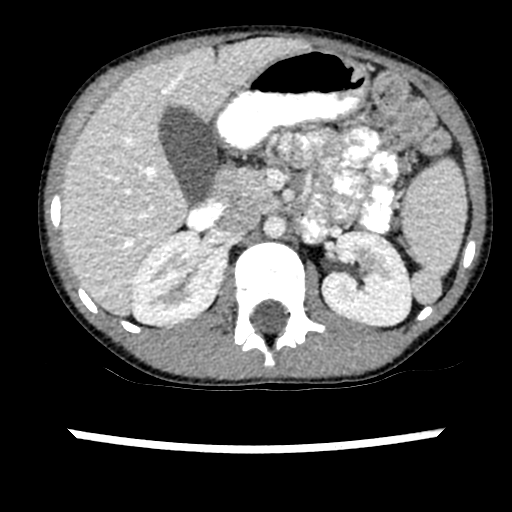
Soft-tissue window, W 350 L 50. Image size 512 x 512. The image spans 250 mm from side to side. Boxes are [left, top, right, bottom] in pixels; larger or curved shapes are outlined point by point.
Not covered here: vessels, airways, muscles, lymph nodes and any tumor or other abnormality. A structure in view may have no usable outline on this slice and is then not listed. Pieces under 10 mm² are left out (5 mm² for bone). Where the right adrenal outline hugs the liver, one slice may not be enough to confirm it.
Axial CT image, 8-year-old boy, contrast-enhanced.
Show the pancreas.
At [229, 167, 284, 215].
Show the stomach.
Outline 319,48 339,52 365,70 369,77 369,90 362,110 349,119 278,129 261,148 254,151 235,151 224,147 216,134 214,121 232,95 268,64.
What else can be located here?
- Vertebral canal: [251, 300, 285, 332]
- Liver: outline 259,37 301,40 310,47 263,65 239,85 209,119 187,105 167,104 162,108 156,125 157,138 185,202 185,217 175,229 156,241 135,267 130,281 128,313 116,315 109,312 76,278 62,236 63,179 82,131 107,96 136,72 183,54 207,48 218,49
- Gallbladder: outline 169,106 184,107 194,111 212,128 217,142 217,157 209,191 201,201 190,207 160,141 160,119
- Spleen: outline 444,157 451,157 461,171 467,218 455,260 441,279 441,294 434,303 424,305 415,298 411,286 413,274 423,266 404,238 401,212 406,192 415,178 430,164
- Duodenum: outline 223,164 234,164 237,167 235,182 227,207 221,218 211,227 203,231 193,231 186,226 186,216 188,211 207,197 212,188 216,171 218,167; [293, 208, 329, 244]
- Small bowel: outline 360,115 378,133 382,146 400,157 389,233 356,229 353,221 334,224 322,208 308,205 313,178 310,171 303,179 302,206 291,214 292,204 299,194 288,187 291,178 275,156 275,146 284,132 323,128 348,122
- Large bowel: outline 387,70 399,74 411,90 432,108 440,123 448,130 453,145 446,154 427,159 416,147 394,150 384,146 379,132 367,119 366,108 374,78 378,73
- Right kidney: outline 183,231 197,234 207,248 226,249 227,264 221,284 212,302 195,317 171,325 144,323 132,311 132,285 136,272 159,242
- Left kidney: outline 351,231 382,236 401,257 411,296 409,313 401,322 376,326 352,321 335,313 324,301 322,281 331,272 349,274 356,281 358,290 366,287 362,277 368,273 367,270 357,261 345,259 336,252 337,239
- Bone: [50, 196, 60, 226]; [78, 288, 97, 312]; [121, 321, 139, 332]; outline 267,242 282,244 297,255 304,272 302,304 305,316 324,327 320,332 308,330 304,340 294,347 283,345 277,348 277,341 285,331 290,312 282,302 273,298 257,303 248,319 254,333 262,339 271,355 272,365 265,364 266,355 261,350 250,348 244,351 243,345 237,344 234,338 239,314 236,263 246,250; [418, 307, 431, 319]; [463, 241, 475, 267]
- Body surface (skin): outline 235,25 320,28 353,36 404,56 430,71 447,87 467,113 481,140 492,194 491,243 483,272 454,317 407,360 381,375 345,383 235,387 202,387 157,379 127,364 95,339 69,311 50,279 39,240 39,183 52,133 75,92 99,68 131,50 183,32